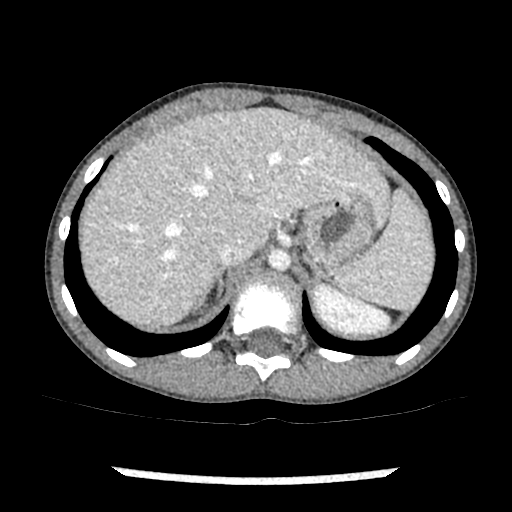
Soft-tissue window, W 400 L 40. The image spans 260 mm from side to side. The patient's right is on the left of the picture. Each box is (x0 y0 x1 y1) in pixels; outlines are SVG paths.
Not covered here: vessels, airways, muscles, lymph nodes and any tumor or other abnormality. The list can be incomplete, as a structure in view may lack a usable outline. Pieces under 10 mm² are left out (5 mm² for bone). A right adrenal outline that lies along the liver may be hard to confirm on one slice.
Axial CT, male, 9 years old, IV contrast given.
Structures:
The spinal canal is at outline M264 327L276 330L283 338L282 348L273 355H260L252 351L248 346L247 340L249 335L253 331Z. Right lung at outline M82 197L75 220L77 250L81 273L95 299L116 318L147 334L191 332L209 324L225 310L223 322L208 339L190 347L156 355H131L107 345L86 324L64 276V249L72 225L73 212Z. Left lung at outline M369 138L380 140L416 164L428 176L449 213L453 245L457 253L455 282L435 324L410 347L379 355L323 347L310 334L302 314L306 300L313 321L330 336L348 342L379 340L391 336L408 321L432 283L438 250L430 211L417 189L366 141Z. Liver: outline M254 108L282 110L309 120L374 163L389 187L388 214L384 225L379 230L377 228L372 207L362 195L341 192L324 196L284 214L272 225L267 240L259 247L255 248L240 238L222 243L215 253L216 267L211 279L187 313L178 320L143 326L122 318L98 297L84 268L82 226L94 193L113 167L148 138L205 114Z. The spleen is at outline M399 188L417 205L429 232L434 256L429 284L417 304L408 310L365 301L346 292L335 282L336 274L364 254L383 233L388 223L392 195Z. Stomach at outline M337 195H355L366 200L373 216L374 235L370 243L352 258L337 265H323L316 262L306 249L302 234V219L312 205Z. The right adrenal gland is at outline M221 266H224L225 268L222 274L223 287L218 300L216 302L218 288L217 279L201 304L193 312H191Z. The left adrenal gland is at outline M303 255L309 258L331 279V281L321 279L319 282L314 284L312 282L313 271L303 261Z. Left kidney at outline M320 284L331 286L351 298L381 310L389 317V326L383 331L369 335L346 334L332 330L318 318L313 308L312 292Z. The bones are at (59 218 69 238); (62 288 75 314); (84 159 102 181); (107 350 133 366); (183 344 210 357); outline M257 284L278 290L292 307L293 313L287 322V329L285 331L270 325L257 327L245 333H237L234 330V318L237 313L236 306L240 296L249 287Z; outline M247 353H252L262 358L281 356L289 361V365L287 367L275 369L268 376L262 378L255 368L251 365L239 364L236 361V358L239 355Z; (320 349 350 361); (397 346 419 363); (437 182 449 202); (446 292 457 315); (455 231 464 249). Skin surface at outline M212 82L304 89L361 104L411 135L450 176L463 200L473 233V290L466 312L451 337L417 371L377 391L330 404H297L266 399L193 402L169 397L112 375L90 359L63 329L48 296L46 243L56 207L72 174L107 134L142 107L175 90Z.